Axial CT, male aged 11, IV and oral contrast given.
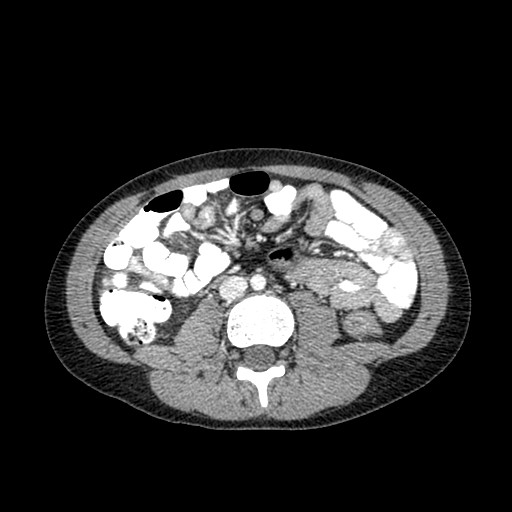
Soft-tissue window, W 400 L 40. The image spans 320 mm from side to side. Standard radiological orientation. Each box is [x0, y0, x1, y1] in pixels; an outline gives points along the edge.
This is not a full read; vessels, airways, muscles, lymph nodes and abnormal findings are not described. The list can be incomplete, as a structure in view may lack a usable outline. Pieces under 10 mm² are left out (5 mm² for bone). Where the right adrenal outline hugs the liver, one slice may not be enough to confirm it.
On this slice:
[{"structure": "large intestine", "location": ["outline 103,269 132,272 166,293 171,304 171,314 166,320 155,323 156,334 150,344 126,345 118,331 103,321 97,302 97,286", "[265, 243, 298, 272]", "[343, 310, 382, 338]"]},
{"structure": "small intestine", "location": ["outline 248,169 269,172 298,189 304,184 318,182 328,191 343,189 393,228 411,250 417,269 418,287 411,308 397,322 387,324 378,319 369,305 336,310 305,284 284,279 303,256 353,262 374,274 376,272 347,245 326,236 312,236 305,230 313,205 309,199 283,229 261,232 258,230 267,218 275,214 268,211 260,197 237,196 227,188 209,193 208,200 199,206 209,204 214,207 216,219 213,225 203,229 190,227 161,237 173,251 189,257 190,267 194,265 198,247 203,242 218,245 231,259 221,272 187,298 172,295 131,269 104,266 102,257 107,246 145,201 170,188", "[224, 196, 240, 217]"]},
{"structure": "skeleton", "location": ["outline 261,295 274,297 288,307 293,318 291,334 281,345 276,346 267,343 253,343 244,347 234,345 229,339 227,331 229,313 235,305 243,300", "outline 280,365 284,367 284,373 283,375 273,377 268,382 266,388 267,404 264,407 260,403 257,387 249,380 238,379 236,375 236,372 239,367 247,368 254,372 263,372 271,367"]},
{"structure": "outer skin contour", "location": ["outline 232,148 301,150 365,166 401,185 437,217 461,256 469,282 471,308 467,331 458,351 435,377 384,407 334,425 288,431 233,431 159,419 100,393 64,366 48,338 44,299 52,266 70,232 102,199 133,178 176,160"]}]